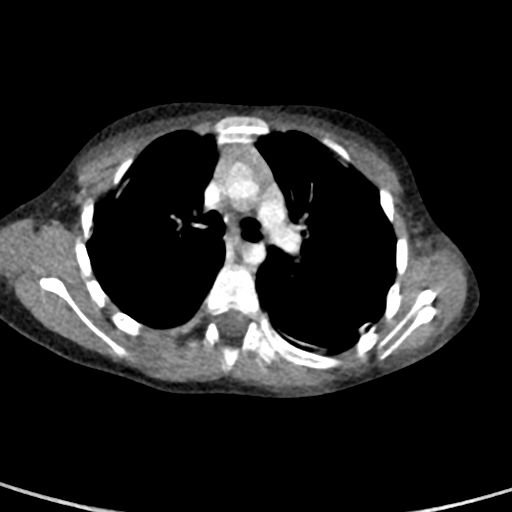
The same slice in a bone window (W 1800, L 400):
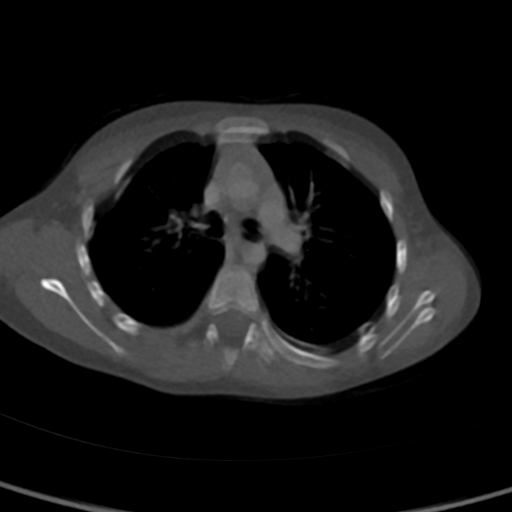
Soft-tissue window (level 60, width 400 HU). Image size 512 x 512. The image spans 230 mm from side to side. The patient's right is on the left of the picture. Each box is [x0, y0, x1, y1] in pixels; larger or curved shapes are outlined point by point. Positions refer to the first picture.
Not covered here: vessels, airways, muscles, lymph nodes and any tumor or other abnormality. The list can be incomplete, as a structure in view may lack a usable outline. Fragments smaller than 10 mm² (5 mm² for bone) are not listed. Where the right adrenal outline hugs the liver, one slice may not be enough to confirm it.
Axial CT image, girl, 5 years old, contrast given.
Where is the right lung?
Outline 176,132 188,132 202,143 212,142 215,146 203,199 190,211 195,218 204,217 204,222 192,220 189,225 200,231 207,229 220,237 223,261 194,312 180,323 160,327 135,319 113,301 96,276 88,243 94,233 97,207 108,198 117,200 129,183 129,172 141,154 158,139 with a hole 172,212 184,221 180,235 173,231 174,225 169,219.
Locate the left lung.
Outline 291,132 316,142 327,156 353,172 374,191 395,239 395,269 383,299 382,311 358,326 352,334 353,340 339,349 303,341 283,331 272,320 258,288 258,273 271,251 298,266 304,257 303,244 312,236 310,212 288,207 284,191 259,149 260,144 272,141 276,135 285,136.
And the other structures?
Thymus: outline 229,144 247,144 252,146 257,151 269,169 273,178 265,188 262,189 259,187 255,180 253,169 242,160 237,160 233,164 225,179 220,180 214,177 214,173 220,161 222,149 224,146
Esophagus: [233, 260, 249, 269]
Bones: outline 52,277 56,278 64,285 69,296 85,317 99,331 122,348 125,352 124,353 119,354 114,351 113,348 106,341 83,321 65,299 52,291 44,289 40,285 39,282 42,278; [75, 242, 90, 276]; [82, 204, 92, 237]; [86, 280, 105, 306]; [113, 312, 139, 334]; [114, 159, 131, 182]; [206, 324, 217, 343]; [207, 264, 257, 313]; [217, 117, 267, 143]; [224, 349, 237, 367]; outline 262,318 266,320 270,330 290,345 305,352 332,359 336,361 336,363 328,367 312,367 303,364 296,364 278,351 275,351 273,353 274,356 267,361 260,355 256,348 244,349 244,339 250,324 254,323 256,328 259,330 261,328; [325, 140, 348, 158]; [358, 328, 376, 355]; outline 425,290 431,290 435,292 435,296 429,304 435,310 435,313 429,321 421,323 414,328 396,347 382,357 383,354 410,327 417,313 416,312 412,314 385,343 381,345 381,342 407,316 412,309 419,294; [381, 190, 393, 219]; [386, 283, 401, 319]; [397, 239, 407, 273]
Skin surface: outline 182,101 327,106 355,114 383,131 407,160 427,207 462,248 474,268 479,298 468,323 441,348 403,369 334,393 293,399 161,391 72,362 2,324 1,214 41,190 93,135 111,122 143,108